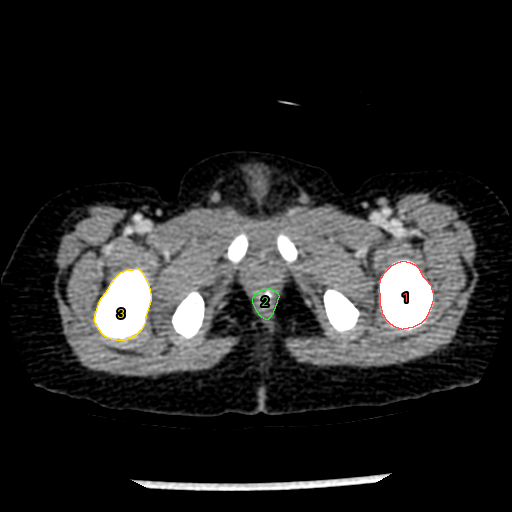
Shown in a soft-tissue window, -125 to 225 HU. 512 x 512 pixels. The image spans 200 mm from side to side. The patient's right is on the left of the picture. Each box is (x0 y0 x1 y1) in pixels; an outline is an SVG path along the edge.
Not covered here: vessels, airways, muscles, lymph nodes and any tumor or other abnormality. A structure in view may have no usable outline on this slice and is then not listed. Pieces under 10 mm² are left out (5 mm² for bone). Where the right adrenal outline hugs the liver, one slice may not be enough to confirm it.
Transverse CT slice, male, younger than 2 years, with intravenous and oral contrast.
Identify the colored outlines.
1: left proximal femur
2: rectum
3: right proximal femur
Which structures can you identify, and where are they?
- Rectum: (252 288 279 319)
- Right proximal femur: outline M138 268L143 273L151 293L145 323L142 329L130 338L116 340L106 337L94 322L98 302L120 272Z
- Left proximal femur: outline M400 261L416 265L431 285L433 292V301L426 318L413 327L403 329L393 326L385 319L380 306L379 293V282L383 273L391 265Z
- Other bones: (172 292 204 338); (228 235 247 261); (277 235 297 261); (324 290 359 331)
- Skin surface: outline M230 151L268 152L317 166L343 192H353L377 174L420 170L461 172L489 187L506 210L511 270L499 332L477 381L464 387L377 406L278 415L230 412L206 417L111 409L87 399L39 387L18 349L2 284L4 269L33 216L50 199L66 190L106 182L149 186L164 199L171 200L178 193L180 181L189 168L205 158Z